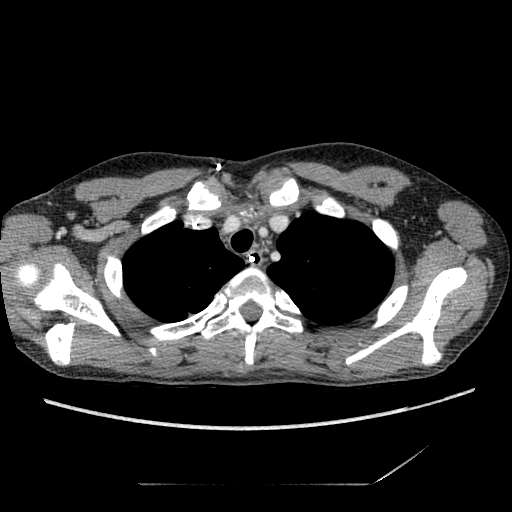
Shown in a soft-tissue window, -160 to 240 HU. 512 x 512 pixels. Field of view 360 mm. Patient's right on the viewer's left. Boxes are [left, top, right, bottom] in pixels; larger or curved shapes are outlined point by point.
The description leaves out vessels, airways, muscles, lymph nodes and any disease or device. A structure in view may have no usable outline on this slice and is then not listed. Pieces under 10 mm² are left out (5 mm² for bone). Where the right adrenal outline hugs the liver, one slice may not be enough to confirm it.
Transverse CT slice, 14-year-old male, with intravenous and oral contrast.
Anatomy:
Spinal canal: [240, 302, 261, 318]. Right lung at outline 173,222 180,222 183,230 215,229 223,247 242,260 243,266 202,309 189,311 177,321 163,321 139,307 128,294 122,263 135,244. Left lung: outline 309,212 362,224 375,235 393,261 393,276 381,300 354,319 321,323 307,317 288,292 268,274 268,267 282,258 277,247 280,235. Esophagus at [245, 248, 264, 265]. Bones: [17, 265, 37, 285]; outline 56,264 61,264 68,271 72,281 78,288 98,301 104,313 117,329 118,335 63,310 42,309 36,303 34,299 54,278; [45, 323, 74, 363]; [104, 257, 121, 296]; outline 166,206 175,211 174,217 148,233 143,234 142,224 148,218; [150, 348, 155, 354]; outline 249,268 265,275 272,298 276,298 276,292 282,291 288,296 298,313 283,309 275,303 274,307 282,315 298,320 301,331 291,332 273,325 256,331 252,363 245,360 245,342 252,332 250,330 242,331 232,327 208,338 197,330 176,339 165,340 152,333 151,330 155,327 180,322 201,312 217,295 223,294 226,298 223,307 205,322 219,317 229,307 228,302 231,299 225,290 238,274 with a hole 250,298 263,307 259,321 252,328 244,322 238,311 238,307; [187, 182, 220, 209]; [269, 179, 298, 206]; outline 328,198 333,200 342,208 343,214 341,216 331,215 329,213 322,212 316,208 317,206 320,206 325,199; outline 450,268 463,269 466,279 459,287 448,292 442,300 440,314 432,333 434,345 440,354 437,360 431,363 424,363 422,361 424,339 417,331 409,331 392,338 365,356 349,364 346,363 346,359 350,356 366,349 411,322 421,309 425,295 434,278 442,271; [373, 220, 397, 247]; outline 401,286 407,287 406,296 402,306 388,321 381,325 375,326 378,320 378,312 381,305 397,288. The skin surface is at outline 328,142 368,146 429,172 478,204 503,232 510,246 510,279 483,330 446,371 421,381 351,389 301,383 174,387 140,382 71,381 43,371 21,353 1,296 0,282 1,220 15,205 91,166 124,154 156,151 244,160 288,148.